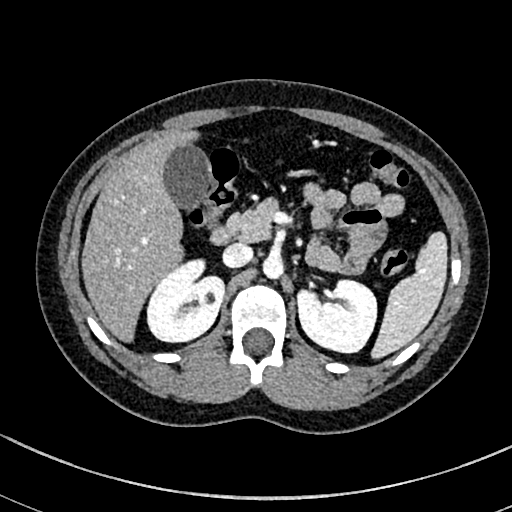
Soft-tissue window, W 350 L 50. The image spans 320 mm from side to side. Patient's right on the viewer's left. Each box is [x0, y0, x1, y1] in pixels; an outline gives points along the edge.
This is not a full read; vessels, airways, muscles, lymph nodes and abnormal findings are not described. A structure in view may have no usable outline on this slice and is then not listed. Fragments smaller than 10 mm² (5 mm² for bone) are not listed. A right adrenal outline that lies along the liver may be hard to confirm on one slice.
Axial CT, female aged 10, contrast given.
Structures:
Liver: outline 190,130 199,131 199,137 192,142 170,146 161,159 158,172 160,190 178,210 183,221 183,256 149,290 139,311 133,339 125,343 103,323 84,285 82,255 92,211 106,182 134,152 161,136
Right kidney: outline 198,257 205,259 206,266 195,281 214,275 221,278 225,285 217,315 210,327 193,339 183,342 162,341 151,332 146,322 150,295 167,273
Gallbladder: outline 179,144 191,144 199,147 206,155 210,165 210,180 207,191 202,201 190,209 178,207 165,194 161,185 161,171 164,159 167,153
Large intestine: outline 217,146 232,148 239,157 240,171 233,182 238,197 222,214 221,220 209,231 204,225 194,229 187,223 185,213 197,208 204,201 208,193 212,180 212,167 208,154; [368, 148, 411, 188]; [380, 247, 409, 277]
Duodenum: [208, 224, 232, 246]
Pancreas: [225, 195, 279, 243]
Spinal canal: [242, 327, 274, 355]
Left kidney: outline 340,279 360,282 371,290 377,301 374,327 364,345 356,352 341,352 319,345 305,333 298,316 296,294 300,288 316,292 322,303 334,302 343,305 343,299 333,296 333,290
Small intestine: outline 306,181 317,182 323,191 334,188 343,192 347,203 351,189 363,181 377,185 382,196 400,193 405,197 404,211 385,219 387,235 362,274 324,271 304,262 304,252 312,232 326,235 329,248 340,259 344,258 349,246 348,233 343,228 310,227 313,205 301,204 302,186
Left adrenal gland: [309, 273, 325, 280]
Spleen: outline 437,230 444,232 446,237 447,267 443,291 435,312 427,325 401,348 382,358 372,357 372,347 390,291 414,272 417,255
Skeleton: [88, 318, 110, 344]; [154, 353, 179, 362]; outline 254,286 266,287 277,293 283,301 285,311 284,337 281,346 282,363 279,366 266,365 261,373 261,381 256,384 251,381 251,372 246,364 230,361 234,348 232,306 240,292 with a hole 255,326 266,328 275,339 271,355 257,365 243,353 241,344 243,334; [326, 363, 348, 373]; [393, 343, 419, 364]; [452, 260, 460, 282]
Outer skin contour: outline 245,78 318,84 365,98 399,114 428,135 453,160 469,181 483,210 489,240 489,283 473,339 437,384 395,415 374,425 345,433 320,435 293,431 258,419 201,427 177,427 148,421 122,409 88,383 61,352 44,319 36,287 38,233 48,200 75,158 104,131 144,106 193,88